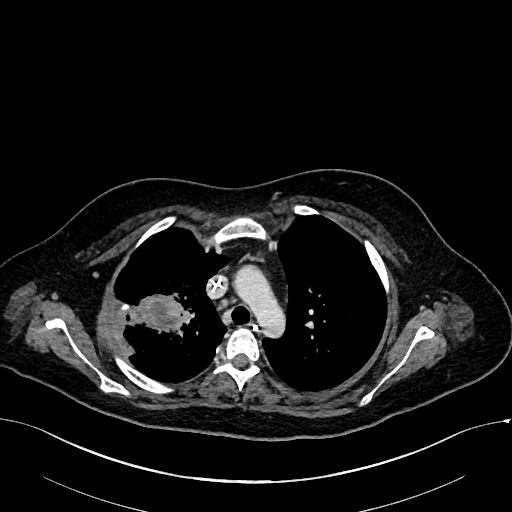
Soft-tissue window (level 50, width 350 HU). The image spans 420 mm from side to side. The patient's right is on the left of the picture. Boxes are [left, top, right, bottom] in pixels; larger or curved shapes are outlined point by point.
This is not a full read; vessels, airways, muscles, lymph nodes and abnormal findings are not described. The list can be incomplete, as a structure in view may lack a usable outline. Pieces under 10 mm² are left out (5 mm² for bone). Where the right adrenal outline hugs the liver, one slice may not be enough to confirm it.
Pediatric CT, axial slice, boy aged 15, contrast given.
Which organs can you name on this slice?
Spinal canal, right lung, left lung, thymus and esophagus.
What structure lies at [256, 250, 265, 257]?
Thymus.
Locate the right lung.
Outline 169,228 186,230 205,254 215,254 226,260 205,282 205,294 225,331 215,343 215,353 208,364 192,377 180,381 161,381 141,371 131,361 137,352 125,332 139,325 157,334 183,338 184,327 196,316 195,310 184,302 188,296 179,291 155,291 130,303 121,299 115,290 120,273 136,249 151,236; 66.4 cm².
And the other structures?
- Spinal canal: [233, 354, 247, 366]
- Left lung: outline 314,215 330,220 362,246 385,294 385,322 373,352 346,379 332,387 316,390 293,387 283,380 268,360 262,344 266,338 278,340 286,331 290,300 286,272 278,253 280,240 296,219 with a hole 311,307 314,310 311,316 307,312 with a hole 310,319 314,322 312,330 303,325; 99.4 cm²
- Esophagus: [246, 322, 262, 336]; 1.0 cm²
- Bones: outline 57,318 63,321 69,337 82,355 94,365 94,368 108,379 122,386 127,393 122,393 113,390 105,391 101,387 102,380 99,374 96,371 95,372 89,364 75,351 68,341 69,338 64,330 60,327 46,327 45,324 47,321; outline 117,359 121,360 132,369 147,378 167,388 169,391 155,392 139,386 123,372 117,363; outline 166,218 174,219 168,226 153,232 139,244 137,244 141,237 151,227; outline 227,363 242,372 249,369 253,365 256,366 259,369 259,371 249,377 243,383 240,389 235,379 227,371 219,371 216,373 214,372 218,367; outline 241,218 250,219 256,224 258,224 265,233 264,237 262,238 244,235 232,237 219,242 216,241 216,235 225,226; [226, 329, 258, 360]; [295, 206, 316, 213]; outline 422,326 425,326 431,330 434,333 433,336 430,338 425,338 417,341 409,351 405,361 380,384 372,394 369,401 361,405 360,403 363,398 374,389 379,382 389,374 404,358 410,348 416,332; outline 366,242 368,242 374,248 383,263 387,274 387,289 384,286 377,270 370,259 365,246
- Skin surface: outline 321,168 365,172 400,188 419,205 444,240 474,264 499,291 510,306 511,350 488,375 430,403 346,435 325,439 253,441 133,425 101,415 41,383 0,366 1,262 46,239 97,196 143,178 177,178 215,187 250,187